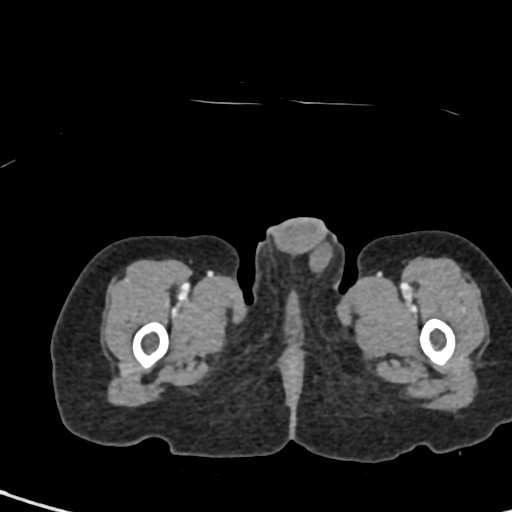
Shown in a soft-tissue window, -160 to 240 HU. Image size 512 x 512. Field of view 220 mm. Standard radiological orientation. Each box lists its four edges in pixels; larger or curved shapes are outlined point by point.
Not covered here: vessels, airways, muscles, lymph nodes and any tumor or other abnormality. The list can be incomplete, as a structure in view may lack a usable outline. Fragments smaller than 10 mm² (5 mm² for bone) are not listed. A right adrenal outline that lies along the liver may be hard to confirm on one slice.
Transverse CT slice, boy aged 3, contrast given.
Structures:
Gonad (testis): left=308, top=242, right=332, bottom=272. The skeleton is at left=134, top=322, right=167, bottom=366; left=420, top=320, right=454, bottom=364. Outer skin contour at outline (295, 218) (320, 222) (351, 252) (382, 237) (414, 231) (448, 232) (479, 248) (510, 279) (510, 425) (474, 445) (454, 451) (419, 450) (384, 462) (353, 463) (323, 457) (299, 447) (287, 447) (256, 457) (203, 458) (181, 455) (156, 442) (106, 446) (79, 437) (64, 424) (54, 396) (51, 340) (58, 315) (73, 284) (94, 256) (119, 240) (145, 235) (212, 236) (226, 242) (241, 255) (248, 256) (273, 227).